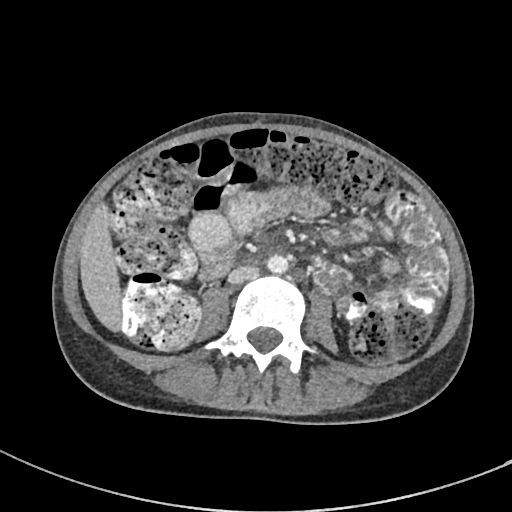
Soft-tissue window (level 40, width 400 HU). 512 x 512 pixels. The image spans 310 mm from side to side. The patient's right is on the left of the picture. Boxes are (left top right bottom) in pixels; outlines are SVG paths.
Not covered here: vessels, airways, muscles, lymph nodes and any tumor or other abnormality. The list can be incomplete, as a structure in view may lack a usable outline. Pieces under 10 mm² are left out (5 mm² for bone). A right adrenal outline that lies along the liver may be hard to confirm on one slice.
Axial CT image, female aged 15, contrast given.
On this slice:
Liver: outline M104 203L108 209V232L120 298V325L117 330L107 327L93 311L84 291L81 274L84 235L92 214Z. Large intestine at outline M186 141L199 145L200 156L192 176V205L180 222L179 230L197 256V271L192 278L175 283L198 300L201 324L197 335L185 347L165 352L147 351L130 340L122 329V299L127 277L115 263L119 241L110 227L111 198L117 184L137 165L173 144Z; outline M258 126L306 134L371 156L396 172L399 186L375 204L365 201L349 205L329 201L311 187L275 181L258 167L234 155L228 147V137L233 131Z; outline M400 302L424 313L431 319L432 330L429 336L414 353L403 359L376 366L362 364L353 355L348 343L352 326L368 312L386 314L394 311Z. Small intestine at outline M211 136L223 137L228 151L235 158L257 168L275 183L311 189L331 203L333 209L324 217L306 218L289 213L270 220L243 239L233 266L226 274L202 282L197 279L200 258L187 235V225L194 204L193 179L201 158V141Z; outline M399 190L417 194L435 220L449 262L447 293L433 315L400 300L390 311L370 309L356 319L348 320L316 285L314 271L332 262L344 268L366 289L376 290L383 285L378 274L380 259L390 257L403 264L410 252L397 243L379 241L330 247L323 241L321 232L357 216L382 220L386 213V199Z. Bones: outline M272 276L291 284L303 299L304 312L299 332L303 343L312 350L302 351L296 372L290 368L291 361L281 354L273 355L260 371L250 353L243 352L236 356L230 351L225 355L218 347H206L227 332L238 296L244 287L259 278Z with a hole M259 325L274 327L283 336L281 343L266 354L259 353L246 339V334Z. The skin surface is at outline M227 112L297 114L340 126L402 162L443 203L461 235L469 259L473 281V321L467 351L458 371L430 401L397 417L339 425L190 417L143 411L110 401L92 390L70 367L54 328L52 278L60 242L76 209L113 166L138 148L183 124Z.